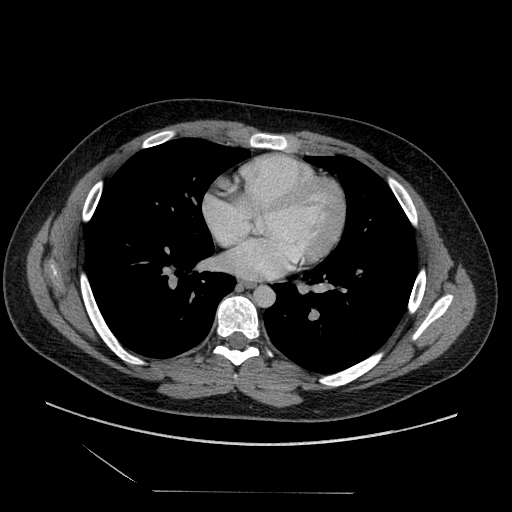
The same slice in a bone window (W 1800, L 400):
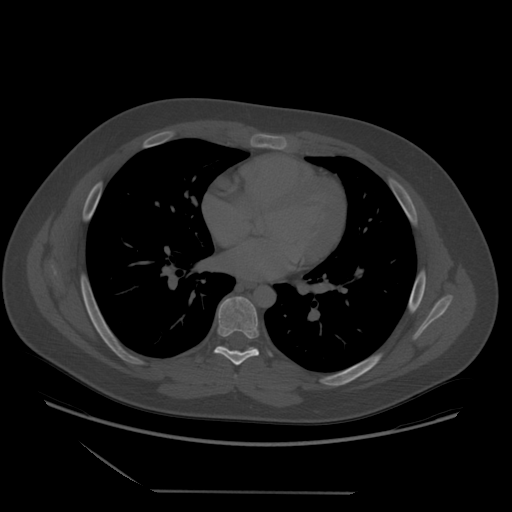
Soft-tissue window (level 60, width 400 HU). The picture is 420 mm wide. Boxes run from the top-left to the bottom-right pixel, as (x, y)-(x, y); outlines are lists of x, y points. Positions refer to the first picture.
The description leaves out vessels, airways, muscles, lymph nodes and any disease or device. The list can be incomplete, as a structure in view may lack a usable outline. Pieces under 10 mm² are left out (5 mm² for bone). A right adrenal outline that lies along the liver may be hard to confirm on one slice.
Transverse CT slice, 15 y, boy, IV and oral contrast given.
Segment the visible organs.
| Organ or tissue | Where |
|---|---|
| Right lung | outline (180, 138) (198, 138) (248, 153) (247, 157) (222, 171) (203, 194) (201, 215) (213, 243) (213, 252) (196, 261) (187, 274) (221, 272) (232, 276) (235, 284) (219, 300) (207, 334) (196, 345) (170, 357) (151, 357) (127, 347) (106, 322) (86, 270) (86, 233) (106, 185) (126, 162) (141, 150) with a hole (190, 195) (193, 195) (198, 201) (196, 206) (191, 202) with a hole (165, 245) (170, 248) (168, 256) (163, 251) with a hole (146, 260) (150, 263) (135, 263) (136, 261) with a hole (170, 263) (178, 268) (178, 285) (174, 290) (167, 286) (167, 278) (160, 275) (161, 268) with a hole (192, 290) (196, 296) (188, 304) (187, 300); about 154.6 cm² on this slice |
| Heart | outline (272, 151) (289, 154) (332, 176) (344, 192) (346, 209) (337, 243) (319, 262) (293, 277) (264, 281) (242, 277) (223, 268) (204, 218) (202, 201) (210, 185) (223, 172) (244, 160); about 96.3 cm² on this slice |
| Spinal canal | (228, 332)-(246, 349) |
| Esophagus | (243, 280)-(258, 288) |
| Left lung | outline (311, 156) (346, 156) (374, 172) (387, 185) (409, 222) (417, 256) (417, 269) (405, 310) (389, 336) (370, 355) (337, 371) (312, 371) (293, 361) (272, 342) (264, 322) (264, 313) (275, 303) (278, 295) (274, 288) (276, 284) (290, 284) (303, 296) (323, 294) (329, 290) (342, 294) (348, 291) (341, 283) (331, 283) (324, 273) (321, 281) (316, 283) (305, 278) (340, 243) (348, 211) (346, 192) (338, 175) (311, 163) (307, 159) with a hole (357, 267) (364, 269) (360, 278) (353, 275) with a hole (315, 306) (320, 318) (311, 322) (307, 312); about 119.2 cm² on this slice |
| Skeleton | outline (82, 274) (85, 276) (87, 280) (89, 289) (91, 291) (91, 295) (93, 297) (97, 309) (113, 337) (127, 353) (141, 360) (143, 362) (142, 363) (131, 363) (122, 358) (102, 338) (92, 322) (84, 302) (81, 287); outline (99, 182) (102, 183) (100, 187) (99, 198) (91, 216) (85, 221) (83, 219) (84, 204) (92, 188); outline (161, 132) (172, 132) (173, 134) (169, 139) (162, 141) (160, 143) (146, 147) (143, 145) (146, 139); outline (217, 346) (223, 346) (229, 350) (237, 350) (240, 352) (243, 352) (253, 347) (256, 348) (259, 353) (256, 356) (250, 356) (246, 358) (241, 363) (236, 365) (224, 355) (220, 353) (215, 353) (214, 350); (217, 296)-(257, 338); (249, 132)-(286, 149); outline (379, 354) (379, 359) (371, 368) (350, 381) (338, 385) (329, 385) (321, 381) (322, 379) (328, 376) (332, 376) (342, 372) (352, 366); outline (388, 176) (392, 177) (409, 196) (416, 213) (415, 223) (410, 220) (402, 207) (388, 182); outline (423, 269) (425, 275) (425, 287) (423, 295) (418, 306) (414, 311) (411, 311) (409, 308) (409, 298) (416, 279); outline (448, 295) (452, 297) (445, 311) (440, 316) (429, 323) (421, 333) (416, 338) (414, 338) (414, 334) (426, 319) (435, 304) (440, 299) |
| Outer skin contour | outline (176, 98) (228, 100) (350, 118) (387, 130) (432, 158) (453, 182) (473, 215) (495, 272) (495, 317) (485, 342) (470, 363) (438, 385) (382, 411) (347, 421) (304, 425) (183, 417) (134, 407) (89, 387) (27, 345) (14, 328) (6, 309) (1, 290) (1, 266) (14, 229) (28, 203) (67, 154) (97, 127) (138, 106) |